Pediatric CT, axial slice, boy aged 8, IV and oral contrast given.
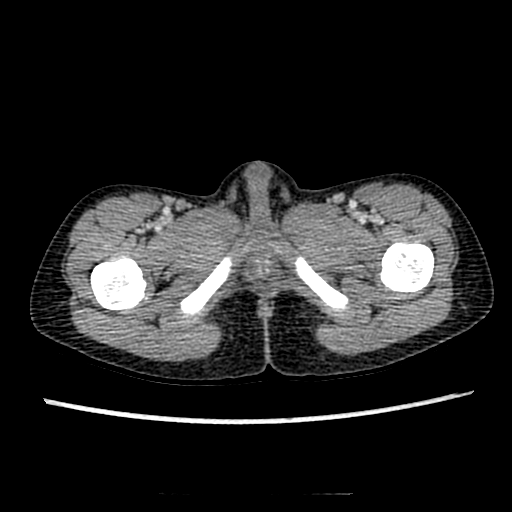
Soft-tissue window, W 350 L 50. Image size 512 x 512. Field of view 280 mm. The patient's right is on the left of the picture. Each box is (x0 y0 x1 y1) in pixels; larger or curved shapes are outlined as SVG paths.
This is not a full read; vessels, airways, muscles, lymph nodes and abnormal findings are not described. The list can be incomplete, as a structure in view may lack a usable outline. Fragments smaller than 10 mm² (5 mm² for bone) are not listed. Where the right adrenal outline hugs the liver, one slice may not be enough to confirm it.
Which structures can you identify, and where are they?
| Organ or tissue | Where |
|---|---|
| Upper right femur | outline M122 259L133 260L137 264L141 272L144 294L137 302L131 305L108 308L104 306L96 296L92 285V274L98 265L113 263Z |
| Upper left femur | outline M396 243L403 245L421 244L430 250L433 258L432 272L428 281L420 288L409 291L394 290L383 282L381 276L383 269L382 259L387 250Z |
| Remaining bones | outline M225 258H227L230 262L229 270L225 280L209 297L201 309L193 313H186L181 307V302L197 289Z; outline M299 258H302L328 285L346 297V303L342 308L332 307L327 304L300 277L295 263Z |
| Body surface (skin) | outline M248 162L273 164L310 188L382 174H412L435 183L458 204L481 243L493 283V299L488 312L475 326L460 335L382 368L310 377L264 372L215 381L164 379L121 369L63 347L36 328L30 314V295L36 272L63 219L84 196L98 188L116 184L155 186L202 194Z |